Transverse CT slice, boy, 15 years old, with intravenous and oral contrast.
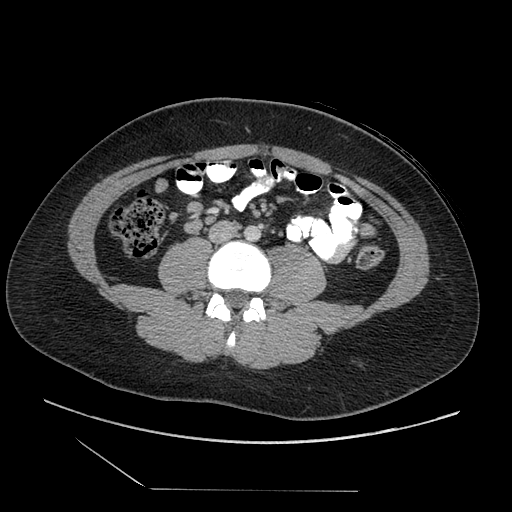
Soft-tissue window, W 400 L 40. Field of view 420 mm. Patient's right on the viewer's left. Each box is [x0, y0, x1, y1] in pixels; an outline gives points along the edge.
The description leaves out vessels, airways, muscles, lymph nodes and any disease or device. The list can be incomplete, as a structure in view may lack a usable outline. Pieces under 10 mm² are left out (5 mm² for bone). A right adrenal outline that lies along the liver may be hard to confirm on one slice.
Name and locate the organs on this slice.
- Large intestine: outline 143,188 161,200 165,206 165,214 159,228 161,245 151,257 129,259 122,250 122,240 108,230 109,216 111,210 117,204 127,205 134,195; [355, 242, 385, 271]
- Small intestine: [173, 160, 239, 194]; outline 272,157 280,159 294,169 322,176 324,181 322,187 312,194 305,194 296,190 288,181 283,181 272,190 253,197 242,211 236,210 231,202 232,195 252,182 255,178 248,167 247,160 250,158 261,158 268,161; outline 331,181 338,182 352,193 361,204 363,221 373,225 377,230 376,237 358,238 345,259 336,263 325,261 304,242 290,241 286,236 286,226 293,214 306,214 328,222 330,220 329,211 333,197 326,184
- Bones: [206, 294, 230, 321]; [208, 242, 270, 291]; [227, 333, 235, 345]; [243, 298, 265, 322]
- Skin surface: outline 217,97 285,102 330,112 384,136 421,165 455,214 477,282 477,331 469,352 452,371 432,385 368,413 332,421 290,421 218,403 166,401 112,389 49,359 20,336 6,304 8,267 20,236 53,186 93,146 131,120 170,104